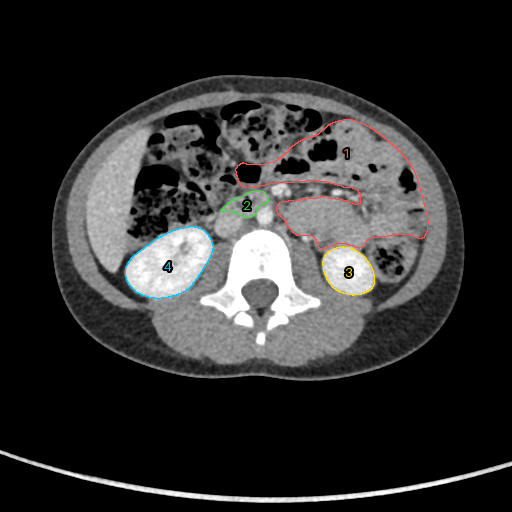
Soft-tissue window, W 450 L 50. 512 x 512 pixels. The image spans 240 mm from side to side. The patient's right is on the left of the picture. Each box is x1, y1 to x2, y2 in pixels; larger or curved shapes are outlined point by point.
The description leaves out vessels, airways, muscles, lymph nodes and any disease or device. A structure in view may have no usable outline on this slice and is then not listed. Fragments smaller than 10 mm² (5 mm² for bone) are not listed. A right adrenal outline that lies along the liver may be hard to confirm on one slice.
CT, axial slice, 5 y, female, contrast given.
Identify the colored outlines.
1: small bowel
2: duodenum
3: left kidney
4: right kidney
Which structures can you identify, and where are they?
Liver: outline [143, 128, 148, 130, 131, 185, 123, 256, 116, 271, 111, 272, 100, 263, 92, 249, 86, 227, 86, 199, 92, 181, 106, 158, 127, 137]
Duodenum: outline [250, 191, 263, 191, 265, 192, 268, 198, 268, 201, 266, 203, 260, 205, 257, 208, 254, 215, 251, 217, 245, 217, 233, 211, 220, 211, 228, 202]
Small bowel: outline [343, 119, 352, 119, 374, 129, 410, 163, 427, 214, 424, 237, 395, 234, 372, 237, 359, 248, 337, 243, 321, 249, 312, 236, 296, 235, 291, 231, 277, 213, 277, 204, 320, 196, 357, 204, 360, 194, 356, 189, 317, 180, 276, 182, 254, 187, 240, 185, 235, 171, 240, 163, 272, 162, 298, 141]
Large bowel: outline [241, 99, 306, 106, 320, 111, 325, 123, 265, 161, 253, 162, 238, 151, 232, 151, 230, 164, 237, 187, 231, 197, 205, 221, 171, 227, 127, 253, 134, 185, 153, 125, 171, 114]; x1=367 y1=236 x2=418 y2=283
Right kidney: outline [188, 226, 203, 229, 213, 245, 207, 263, 192, 285, 181, 293, 161, 298, 148, 297, 136, 292, 128, 284, 125, 276, 125, 267, 130, 258, 163, 234]
Left kidney: x1=322 y1=246 x2=374 y2=295
Bone: outline [260, 229, 273, 232, 283, 240, 288, 250, 295, 286, 320, 302, 316, 307, 289, 315, 286, 323, 271, 329, 267, 328, 267, 324, 275, 313, 271, 305, 277, 298, 279, 289, 269, 278, 251, 279, 241, 287, 241, 294, 249, 306, 245, 313, 252, 320, 251, 326, 237, 324, 234, 321, 235, 314, 228, 317, 215, 306, 200, 302, 202, 297, 218, 292, 226, 284, 235, 243, 242, 236]; x1=256 y1=332 x2=264 y2=344
Body surface (skin): outline [217, 75, 296, 77, 335, 86, 400, 119, 438, 157, 451, 180, 461, 211, 464, 263, 459, 291, 449, 315, 437, 332, 418, 349, 383, 367, 334, 379, 191, 377, 155, 369, 112, 351, 87, 333, 74, 318, 58, 286, 52, 256, 54, 205, 69, 167, 101, 129, 130, 108, 181, 84]